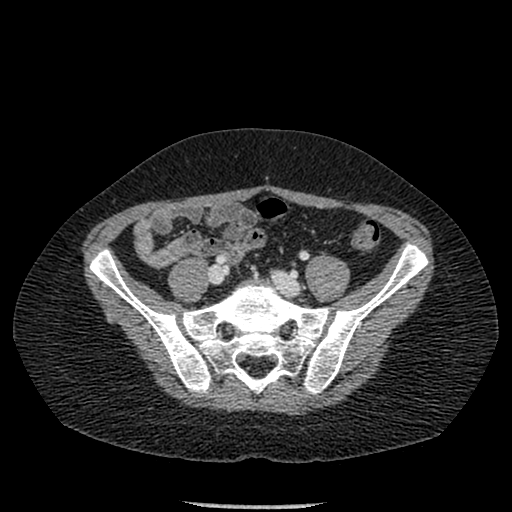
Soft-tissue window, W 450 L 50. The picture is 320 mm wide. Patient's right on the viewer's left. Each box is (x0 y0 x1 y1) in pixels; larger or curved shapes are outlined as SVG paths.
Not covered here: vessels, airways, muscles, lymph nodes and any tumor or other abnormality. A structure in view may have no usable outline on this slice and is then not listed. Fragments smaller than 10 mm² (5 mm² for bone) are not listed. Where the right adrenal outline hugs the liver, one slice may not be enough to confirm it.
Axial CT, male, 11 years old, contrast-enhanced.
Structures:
Small intestine: outline M223 203H238L251 210L256 225L265 235L262 245L236 262L216 254L201 256L188 253L157 268L148 265L136 254L134 227L153 211Z. Large intestine: (255 196 290 221); (351 220 380 250). Bones: outline M104 250L109 252L123 282L138 300L155 312L175 316V324L181 334L197 351L207 368L209 384L205 390H195L186 386L177 373L155 328L142 313L90 269L92 261Z; outline M246 286L272 288L281 299L296 306L314 310L326 308L328 312L321 332L312 340L313 348L305 353L297 367L299 374L292 379L283 373L260 391L251 389L233 372L212 367L200 346L201 342L188 333L183 322L185 312L218 304Z with a hole M290 318L297 322L299 334L288 340L278 338L275 328Z with a hole M223 320L237 326L238 338L229 342L216 338L215 326Z with a hole M239 352L257 357L274 353L279 362L263 379L254 380L235 363Z; outline M408 244L422 252L427 263L359 321L336 374L323 388L315 393L311 392L305 385L310 360L317 346L327 335L336 313L360 308L378 294L388 282Z. The skin surface is at outline M234 128L299 130L354 146L383 163L435 202L467 238L493 294L497 337L469 396L450 421L431 438L398 449L337 461H187L130 451L87 437L66 425L39 391L16 344L13 320L22 284L46 244L81 206L156 152L190 136Z.